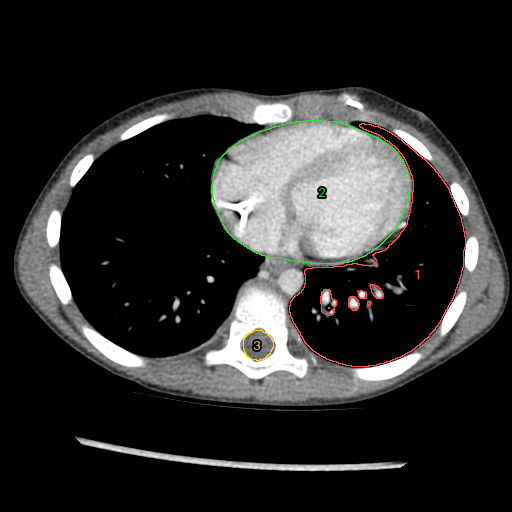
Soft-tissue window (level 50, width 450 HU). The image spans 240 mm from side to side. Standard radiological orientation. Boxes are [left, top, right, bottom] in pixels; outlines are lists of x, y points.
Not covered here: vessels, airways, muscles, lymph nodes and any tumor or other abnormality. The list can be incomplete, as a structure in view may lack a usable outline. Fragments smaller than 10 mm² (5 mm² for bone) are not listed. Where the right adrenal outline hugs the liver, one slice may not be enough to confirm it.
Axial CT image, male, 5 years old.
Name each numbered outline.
1: left lung
2: heart
3: spinal canal
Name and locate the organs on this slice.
Spinal canal: [243, 330, 273, 360]
Right lung: outline 199,112 229,115 259,126 257,131 233,145 216,166 211,181 211,200 225,229 262,255 264,260 256,276 239,291 228,318 207,341 179,355 145,357 103,336 83,318 74,304 58,257 62,210 72,188 105,149 166,120
Left lung: outline 361,123 391,132 435,169 448,187 461,217 465,247 463,267 453,298 429,336 411,351 390,361 351,366 326,359 313,351 293,323 289,305 304,286 306,268 352,263 374,265 376,260 372,254 384,250 407,223 413,190 408,166 393,145 360,127 with a hole 324,289 328,289 336,301 330,315 321,310 320,297 with a hole 351,296 359,304 355,310 348,305
Heart: outline 306,120 340,122 379,138 398,153 408,172 409,192 399,223 379,246 352,261 311,263 256,253 227,232 214,204 214,170 229,148 259,131
Esophagus: [269, 259, 286, 274]
Bones: [46, 211, 60, 246]; outline 52,266 55,266 60,270 69,288 70,298 66,303 62,302 58,297 52,285 49,274 50,268; [70, 155, 92, 185]; outline 85,327 93,330 113,344 136,356 142,361 142,364 138,366 126,366 110,359 95,347 86,337 83,331; outline 155,116 165,117 162,120 130,137 124,139 121,137 122,134 132,126; outline 258,286 272,289 283,303 287,351 292,357 303,359 307,364 306,371 301,377 287,370 276,370 260,378 251,378 227,363 207,361 206,356 210,352 219,351 226,346 239,303 with a hole 256,327 263,328 275,342 274,352 257,362 251,360 239,346 242,338; [255, 104, 292, 123]; outline 416,353 419,354 420,357 403,372 393,377 382,380 365,380 356,375 355,371 358,369 380,366; outline 396,130 401,130 422,143 428,150 431,158 428,159 424,157 400,137 396,133; outline 462,292 466,294 464,306 453,325 444,334 442,334 441,325 444,316 453,301; [451, 183, 468, 214]; [465, 237, 478, 271]
Skin surface: outline 342,87 373,90 425,115 454,147 477,187 510,262 510,300 494,325 461,352 392,391 354,403 284,410 203,402 153,391 104,369 60,338 23,297 16,282 14,255 24,222 64,157 82,138 109,118 146,100 183,90 220,88 258,94 287,94